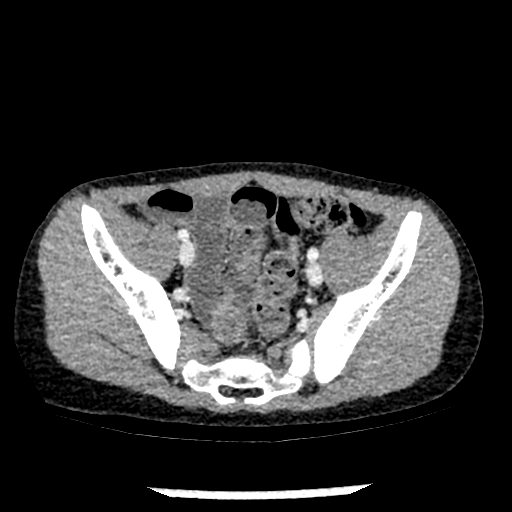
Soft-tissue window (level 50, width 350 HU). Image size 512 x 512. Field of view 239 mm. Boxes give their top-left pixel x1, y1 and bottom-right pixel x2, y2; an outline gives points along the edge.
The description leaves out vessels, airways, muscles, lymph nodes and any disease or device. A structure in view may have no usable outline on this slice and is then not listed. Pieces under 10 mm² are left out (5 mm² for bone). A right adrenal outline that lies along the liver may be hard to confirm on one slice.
Axial CT image, 7-year-old male, IV contrast given.
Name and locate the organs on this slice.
[{"structure": "small intestine", "location": ["outline [162, 188, 223, 191, 227, 194, 227, 211, 233, 223, 245, 228, 268, 226, 271, 230, 257, 267, 249, 303, 224, 309, 211, 320, 207, 331, 190, 309, 191, 300, 183, 282, 184, 271, 196, 256, 190, 231, 186, 227, 153, 221, 139, 209, 147, 197]"]},
{"structure": "large intestine", "location": ["outline [252, 183, 291, 200, 324, 197, 353, 202, 361, 207, 369, 225, 354, 234, 343, 227, 334, 227, 325, 234, 302, 229, 298, 236, 298, 285, 290, 308, 289, 327, 276, 339, 266, 341, 254, 321, 244, 338, 226, 345, 214, 336, 211, 325, 219, 315, 251, 304, 258, 273, 273, 236, 270, 225, 240, 225, 229, 210, 228, 200, 232, 192, 239, 186]"]},
{"structure": "bones", "location": ["outline [84, 204, 100, 215, 121, 254, 136, 269, 156, 279, 163, 288, 180, 331, 172, 369, 165, 367, 155, 356, 135, 317, 129, 312, 130, 307, 125, 299, 91, 256, 81, 222]", "outline [302, 340, 308, 347, 310, 366, 300, 377, 301, 384, 296, 390, 274, 396, 262, 404, 244, 401, 246, 398, 261, 396, 264, 393, 261, 387, 235, 387, 220, 384, 217, 387, 218, 393, 234, 400, 220, 404, 209, 392, 194, 389, 185, 381, 182, 373, 184, 366, 190, 360, 209, 367, 228, 359, 239, 358, 262, 363, 275, 378, 280, 379, 288, 372, 292, 363, 292, 349]", "outline [410, 211, 419, 212, 421, 221, 416, 250, 408, 272, 374, 312, 340, 372, 329, 381, 320, 382, 314, 372, 313, 353, 318, 328, 340, 295, 366, 286, 378, 274]"]},
{"structure": "skin surface", "location": ["outline [224, 161, 311, 164, 408, 186, 435, 202, 465, 242, 481, 286, 481, 339, 462, 379, 441, 397, 412, 409, 341, 423, 272, 428, 215, 428, 97, 416, 64, 409, 50, 402, 30, 374, 13, 329, 14, 300, 22, 261, 34, 232, 48, 211, 66, 192, 89, 180]"]}]